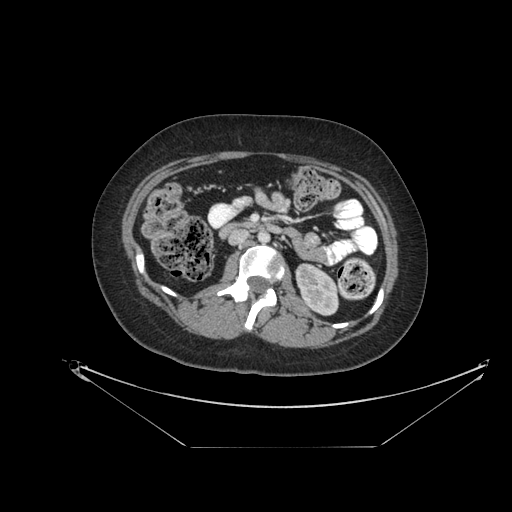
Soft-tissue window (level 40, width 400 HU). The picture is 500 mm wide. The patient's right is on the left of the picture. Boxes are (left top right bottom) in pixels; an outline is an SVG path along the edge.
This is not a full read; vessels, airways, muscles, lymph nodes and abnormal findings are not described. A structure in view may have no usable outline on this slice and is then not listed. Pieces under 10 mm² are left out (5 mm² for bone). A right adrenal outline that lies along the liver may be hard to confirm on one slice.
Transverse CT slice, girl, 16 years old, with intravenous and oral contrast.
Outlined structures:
| Organ or tissue | Where |
|---|---|
| Spinal canal | outline M252 277H259L264 279L268 283V287L264 291H256L252 289L249 284V279Z |
| Duodenum | outline M231 222L270 223L279 226L293 228L297 230L300 234L299 236L293 238L284 233H274L267 229L249 231L244 227L238 226L234 227L227 236L224 239H222L218 235L220 229Z |
| Small intestine | outline M258 187L261 188L270 199L271 194L274 191L280 192L289 199L290 204L288 211L286 213L273 211L259 205L254 200L251 204L246 206L218 228H214L210 225L207 216L212 205L216 203L230 204L234 199L246 195L253 199L255 197L254 191Z; outline M350 198L359 201L363 208L361 215L364 224L373 228L376 232L377 243L373 253L368 255L362 251H355L330 266L299 257L294 249V242L308 232H314L324 246L339 239H348L351 236L348 229L337 228L334 225L333 216V207L338 202Z |
| Large intestine | outline M168 182L179 183L183 209L189 216L201 218L212 234V271L201 281L172 276L157 261L150 239L141 232L144 222L142 212L149 194Z; outline M303 165L313 168L325 179H336L340 184V191L335 198L318 201L311 208L302 212L297 209L293 203V192L290 180L293 177L296 169Z; outline M352 257L360 258L367 262L375 274V283L371 292L367 296L357 300H350L345 298L339 291L337 281L338 267L344 261Z |
| Left kidney | outline M302 263H308L317 267L334 282L336 286L338 304L336 310L332 314L323 315L318 313L311 309L304 301L296 281V269Z |
| Bones | outline M140 254L143 257L142 271H140L138 268L136 260V257Z; (162 287 175 295); outline M262 245L267 246L275 251L265 267L269 277L260 275L249 276L246 279V283L249 287L247 290V296L242 301H236L230 294L227 293L218 295L217 293L219 291L232 285L236 281L240 269V259L246 251L255 246Z; outline M270 288L275 293V303L270 306H264L261 308L256 314L251 328L248 329L245 326V324L252 306L261 298L264 297L267 293V290Z; (277 269 283 277); (333 323 347 327); outline M380 292H382L383 294L382 301L374 311L370 312Z |
| Skin surface | outline M210 114H285L323 118L363 133L389 158L423 223L427 242V280L413 323L385 354L360 367L323 375L276 377L229 370L211 371L190 367L150 351L119 325L100 290L92 261V220L98 200L116 171L149 138L176 122Z |